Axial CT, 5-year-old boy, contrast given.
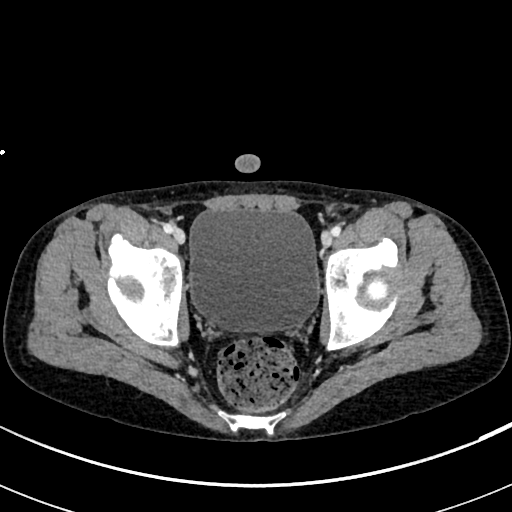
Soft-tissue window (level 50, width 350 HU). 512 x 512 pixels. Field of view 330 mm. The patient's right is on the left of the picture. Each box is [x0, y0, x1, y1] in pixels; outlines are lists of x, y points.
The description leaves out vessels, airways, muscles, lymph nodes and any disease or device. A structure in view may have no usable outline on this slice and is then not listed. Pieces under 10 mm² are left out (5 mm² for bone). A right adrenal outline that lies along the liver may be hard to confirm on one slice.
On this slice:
- Urinary bladder: outline 222,208 288,210 305,220 314,241 319,298 313,311 301,323 274,330 230,331 210,321 196,308 189,287 192,223 200,213
- Rectum: outline 256,336 270,336 284,343 296,361 298,376 292,393 279,406 263,412 247,412 238,409 223,396 216,371 220,353 227,344
- Left femoral head: outline 373,280 380,280 386,284 388,290 387,295 384,298 375,300 368,295 367,287 368,284
- Other bones: outline 116,234 137,248 161,248 179,261 181,294 177,311 176,344 161,345 141,338 126,323 110,298 107,284 111,277 112,261 108,249 with a hole 125,275 133,276 143,285 145,292 141,301 128,300 119,291 114,278; outline 224,412 232,415 238,414 241,416 243,415 253,417 268,417 282,413 285,414 273,426 272,432 269,433 264,427 249,428 239,426 235,430 233,430 222,418; outline 384,238 395,244 397,262 393,267 382,264 379,269 365,271 362,280 356,286 354,299 361,307 378,312 387,308 395,299 391,314 370,336 343,347 328,349 331,322 326,271 330,256 340,250 373,247
- Skin surface: outline 245,156 256,161 258,175 268,180 297,180 398,194 431,206 460,224 487,259 510,314 510,359 498,374 485,385 454,401 382,427 310,441 236,444 180,439 90,415 37,393 13,373 1,351 1,316 18,258 29,239 43,225 62,212 105,194 233,178 238,173 240,159